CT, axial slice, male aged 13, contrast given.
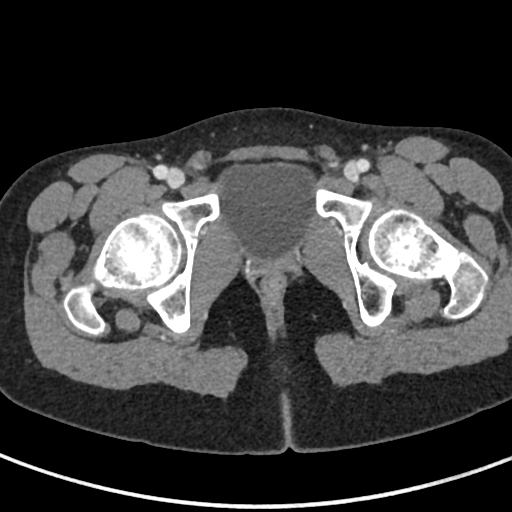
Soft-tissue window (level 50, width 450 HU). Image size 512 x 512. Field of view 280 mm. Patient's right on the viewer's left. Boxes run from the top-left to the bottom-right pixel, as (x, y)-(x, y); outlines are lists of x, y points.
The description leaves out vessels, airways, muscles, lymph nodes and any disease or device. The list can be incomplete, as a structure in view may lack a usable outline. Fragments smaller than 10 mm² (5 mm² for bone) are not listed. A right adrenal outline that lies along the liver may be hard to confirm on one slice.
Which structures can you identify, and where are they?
[{"structure": "urinary bladder", "location": ["outline (256, 163) (299, 164) (310, 169) (315, 178) (313, 225) (294, 253) (273, 263) (255, 261) (239, 248) (226, 227) (220, 206) (219, 186) (224, 172) (234, 165)"], "area": "24.2 cm²"},
{"structure": "rectum", "location": ["(259, 274)-(287, 302)"], "area": "1.9 cm²"},
{"structure": "right proximal femur", "location": ["(64, 282)-(105, 334)", "outline (142, 214) (162, 218) (177, 233) (181, 251) (176, 270) (166, 281) (153, 287) (120, 288) (101, 285) (94, 276) (94, 267) (108, 235) (123, 220)"], "area": "19.4 cm²"},
{"structure": "left proximal femur", "location": ["outline (393, 209) (405, 209) (421, 217) (433, 231) (467, 253) (486, 273) (485, 291) (471, 313) (459, 318) (449, 318) (443, 314) (451, 298) (446, 277) (406, 276) (377, 264) (368, 248) (368, 234) (372, 224)"], "area": "19.5 cm²"},
{"structure": "other bones", "location": ["outline (212, 193) (217, 196) (219, 213) (215, 219) (204, 222) (197, 233) (189, 286) (190, 324) (185, 331) (175, 332) (164, 322) (147, 299) (149, 294) (170, 284) (181, 274) (187, 261) (185, 238) (178, 224) (165, 214) (162, 206) (165, 203) (182, 202)", "outline (320, 189) (371, 203) (369, 213) (359, 229) (355, 242) (356, 257) (361, 264) (367, 263) (370, 269) (390, 278) (396, 285) (391, 295) (389, 313) (375, 326) (366, 324) (360, 315) (358, 293) (344, 245) (346, 232) (342, 224) (333, 216) (320, 215) (316, 209) (316, 193)"]},
{"structure": "skin surface", "location": ["outline (248, 108) (295, 108) (390, 127) (456, 128) (482, 136) (510, 152) (510, 404) (426, 435) (354, 451) (323, 455) (285, 453) (272, 457) (211, 457) (164, 451) (77, 431) (33, 415) (1, 396) (1, 192) (31, 166) (55, 154) (98, 144) (149, 138) (218, 114)"]}]